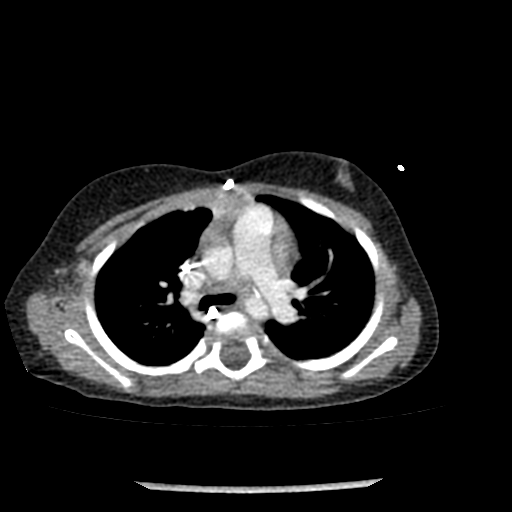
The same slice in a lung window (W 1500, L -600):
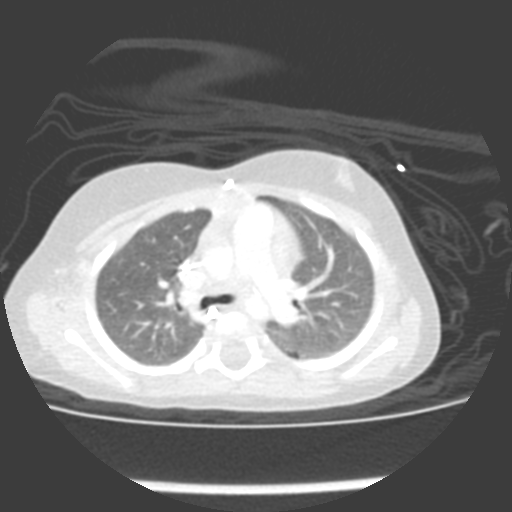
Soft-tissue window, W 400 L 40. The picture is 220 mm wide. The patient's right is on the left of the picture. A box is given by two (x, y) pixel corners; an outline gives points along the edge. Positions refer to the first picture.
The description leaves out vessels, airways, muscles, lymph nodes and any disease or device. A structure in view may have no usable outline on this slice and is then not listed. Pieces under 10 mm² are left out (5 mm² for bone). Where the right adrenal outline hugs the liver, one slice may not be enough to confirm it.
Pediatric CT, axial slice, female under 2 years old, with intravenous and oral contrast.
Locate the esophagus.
At (203, 305)-(225, 323).
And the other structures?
Spinal canal: (219, 338)-(251, 369)
Right lung: outline (198, 208) (209, 211) (209, 220) (200, 232) (192, 253) (177, 267) (175, 286) (167, 291) (164, 301) (159, 304) (181, 315) (186, 314) (200, 324) (203, 327) (201, 336) (187, 353) (174, 361) (142, 363) (124, 352) (106, 332) (96, 308) (98, 276) (109, 259) (140, 229) (172, 212) (192, 212)
Left lung: outline (272, 196) (294, 202) (334, 221) (357, 241) (369, 260) (374, 281) (369, 316) (352, 340) (328, 355) (290, 357) (265, 330) (269, 320) (283, 326) (301, 321) (305, 317) (297, 305) (308, 296) (310, 288) (292, 277) (302, 256) (290, 224) (267, 202) (267, 198)
Left nipple region: (335, 158)-(354, 191)
Bones: outline (67, 329) (72, 329) (75, 331) (88, 348) (97, 357) (117, 371) (121, 376) (127, 378) (130, 384) (125, 386) (85, 349) (75, 343) (68, 341) (64, 335); outline (87, 305) (89, 305) (91, 308) (99, 325) (109, 340) (126, 357) (139, 366) (154, 369) (170, 367) (190, 354) (202, 339) (205, 344) (205, 350) (190, 364) (187, 369) (176, 373) (169, 372) (152, 375) (128, 369) (118, 363) (105, 350) (94, 335) (87, 317); (92, 243)-(114, 273); outline (250, 337) (255, 338) (258, 349) (260, 351) (260, 356) (266, 361) (262, 366) (237, 379) (224, 374) (215, 367) (208, 367) (200, 372) (196, 371) (194, 367) (195, 363) (207, 356) (211, 352) (213, 345) (216, 342) (220, 343) (218, 356) (221, 363) (227, 369) (232, 371) (238, 371) (242, 369) (252, 357) (252, 354) (246, 343) (246, 340); (217, 312)-(245, 331); outline (380, 302) (382, 305) (381, 313) (374, 330) (366, 342) (350, 357) (341, 363) (326, 369) (311, 370) (298, 365) (312, 360) (329, 358) (349, 346) (364, 330); (302, 199)-(333, 217); outline (390, 337) (394, 337) (396, 339) (396, 343) (391, 349) (372, 358) (353, 375) (347, 377) (343, 375) (368, 357); (356, 228)-(378, 266)
Skin surface: outline (283, 151) (317, 152) (344, 159) (367, 174) (391, 202) (427, 280) (437, 311) (437, 344) (421, 371) (383, 394) (355, 403) (292, 411) (239, 411) (149, 407) (96, 399) (44, 380) (29, 369) (12, 332) (6, 312) (6, 297) (22, 267) (77, 192) (105, 174) (131, 166) (174, 164) (220, 169)